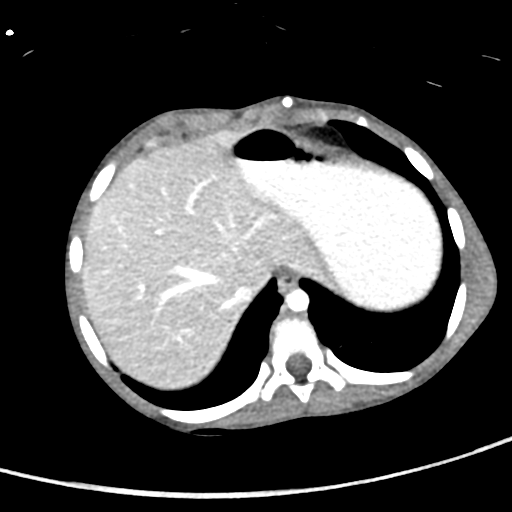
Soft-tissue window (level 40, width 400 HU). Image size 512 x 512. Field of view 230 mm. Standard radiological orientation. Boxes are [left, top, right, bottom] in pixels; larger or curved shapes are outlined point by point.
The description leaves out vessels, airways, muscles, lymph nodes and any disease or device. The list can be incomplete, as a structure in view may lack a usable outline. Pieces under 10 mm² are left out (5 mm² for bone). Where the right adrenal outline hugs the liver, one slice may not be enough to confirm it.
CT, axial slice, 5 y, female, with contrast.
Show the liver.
Outline 224,130 239,132 224,149 227,163 238,182 253,200 279,212 297,227 333,287 290,265 275,265 268,279 242,309 210,371 190,385 173,389 154,387 125,373 114,363 90,316 83,280 90,218 101,196 136,160.
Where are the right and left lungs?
Outline 272,279 275,280 282,302 269,328 267,352 253,382 236,397 202,409 170,409 145,399 124,382 123,378 127,376 161,391 179,391 201,382 221,360 246,309; outline 334,120 362,126 405,155 443,204 457,247 459,285 445,333 438,346 409,369 369,371 345,363 320,341 308,316 310,298 300,286 304,278 358,308 392,313 418,304 430,293 443,261 440,221 425,193 402,175 356,153 332,125.
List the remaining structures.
- Stomach: outline 259,126 273,126 314,148 398,176 425,196 437,220 441,260 433,283 423,297 398,309 380,311 356,305 341,293 318,251 300,227 277,208 254,198 230,164 226,151 230,142
- Esophagus: [280, 270, 297, 288]
- Spinal canal: [287, 356, 310, 375]
- Bones: [69, 237, 82, 272]; outline 80,316 83,316 87,320 98,339 105,354 105,365 97,359 89,348 81,331 79,323; [90, 164, 114, 200]; outline 287,319 307,323 322,353 324,365 337,374 339,372 327,360 328,350 341,362 358,370 375,373 410,372 411,375 403,381 388,384 351,383 345,378 345,383 339,390 329,382 317,379 312,383 313,387 305,402 284,383 273,391 268,400 260,394 236,410 206,422 183,422 162,412 202,410 225,404 240,396 254,383 264,362 269,373 261,385 263,389 274,373 272,358 275,329 with a hole 295,351 303,351 312,362 307,375 310,383 304,386 294,385 293,377 285,369 287,357; [405, 147, 433, 178]; outline 462,284 465,286 466,290 464,309 456,328 453,333 450,336 448,336 448,323 458,290; [448, 208, 464, 248]
- Skin surface: outline 279,96 308,98 354,108 419,148 450,184 477,225 495,268 495,296 485,318 452,357 422,384 387,404 347,415 295,419 249,431 175,429 157,421 109,385 91,365 77,340 68,312 64,277 66,244 74,211 102,158 126,134 150,118 186,108 240,107